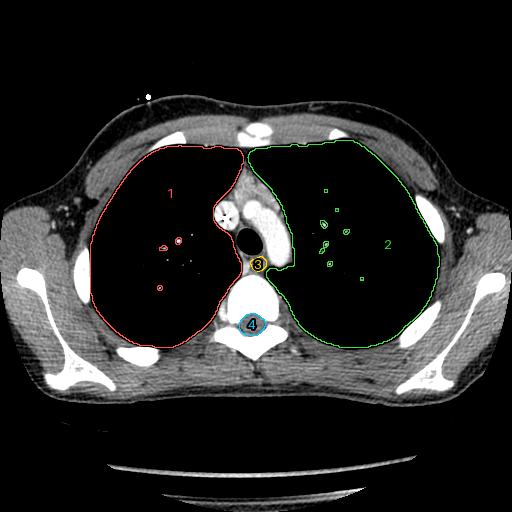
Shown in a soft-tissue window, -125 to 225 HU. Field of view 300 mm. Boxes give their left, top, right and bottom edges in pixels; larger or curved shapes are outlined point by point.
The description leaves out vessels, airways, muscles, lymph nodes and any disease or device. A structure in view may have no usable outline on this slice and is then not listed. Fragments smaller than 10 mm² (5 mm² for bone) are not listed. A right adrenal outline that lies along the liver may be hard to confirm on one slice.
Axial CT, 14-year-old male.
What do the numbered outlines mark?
1: right lung
2: left lung
3: esophagus
4: spinal canal
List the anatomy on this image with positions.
Right lung: outline (178, 145) (237, 148) (243, 155) (235, 182) (213, 208) (214, 221) (231, 236) (241, 262) (241, 272) (219, 302) (211, 320) (186, 341) (173, 347) (139, 345) (116, 332) (94, 306) (90, 293) (90, 243) (102, 212) (130, 170) (151, 152); 81.2 cm²
Spinal canal: outline (250, 313) (255, 313) (259, 315) (264, 319) (266, 323) (264, 328) (257, 335) (245, 335) (239, 329) (240, 320) (246, 314)
Left lung: outline (335, 140) (353, 140) (364, 146) (398, 178) (433, 237) (439, 256) (437, 278) (421, 312) (391, 339) (368, 347) (339, 347) (305, 331) (294, 318) (284, 297) (266, 277) (269, 268) (280, 270) (294, 264) (292, 234) (276, 196) (250, 166) (249, 152) (255, 148) (291, 144) (306, 146); 93.0 cm²
Esophagus: left=250, top=256, right=266, bottom=271
Bones: outline (25, 267) (36, 270) (42, 275) (49, 310) (62, 339) (76, 355) (106, 376) (113, 383) (114, 389) (111, 390) (102, 383) (86, 379) (76, 381) (64, 389) (52, 387) (47, 381) (47, 374) (57, 375) (64, 368) (64, 349) (49, 322) (46, 307) (41, 297) (35, 291) (22, 287) (17, 282) (18, 272); outline (84, 250) (87, 250) (89, 262) (89, 297) (86, 301) (83, 301) (78, 295) (74, 283) (75, 264); outline (121, 347) (152, 348) (155, 350) (157, 359) (147, 366) (137, 365) (128, 361) (118, 353) (118, 350); left=154, top=132, right=185, bottom=147; outline (269, 325) (275, 325) (282, 328) (287, 335) (283, 341) (273, 345) (255, 359) (245, 355) (237, 349) (217, 341) (215, 338) (216, 332) (225, 327) (235, 328) (243, 336) (251, 337) (261, 333); outline (249, 275) (262, 278) (275, 293) (278, 300) (278, 315) (274, 320) (270, 321) (264, 319) (257, 313) (252, 312) (247, 313) (237, 322) (231, 322) (229, 320) (226, 314) (230, 293) (238, 281); outline (258, 123) (266, 125) (271, 130) (269, 134) (262, 136) (260, 138) (262, 141) (265, 140) (267, 143) (260, 145) (242, 145) (238, 139) (238, 135) (244, 133) (251, 138) (256, 137) (257, 136) (255, 134) (250, 133) (247, 130) (247, 128) (252, 124); left=329, top=129, right=344, bottom=139; outline (488, 273) (503, 274) (505, 283) (499, 291) (488, 293) (478, 300) (464, 329) (444, 356) (441, 364) (441, 375) (444, 379) (450, 381) (452, 385) (446, 389) (413, 387) (398, 393) (396, 390) (400, 385) (434, 360) (452, 341) (466, 318) (475, 295) (477, 283) (482, 276); outline (435, 303) (439, 304) (439, 309) (432, 324) (414, 343) (403, 347) (401, 344) (401, 337) (404, 331); outline (417, 197) (426, 200) (436, 210) (439, 215) (444, 229) (444, 237) (441, 241) (434, 236) (422, 215) (416, 201)
Skin surface: outline (177, 94) (255, 105) (342, 100) (382, 108) (414, 127) (464, 186) (501, 206) (510, 215) (510, 300) (491, 355) (479, 377) (448, 401) (416, 407) (308, 396) (184, 397) (100, 404) (63, 401) (44, 393) (33, 381) (20, 355) (1, 299) (1, 215) (17, 200) (58, 180) (100, 129) (116, 115) (142, 101)